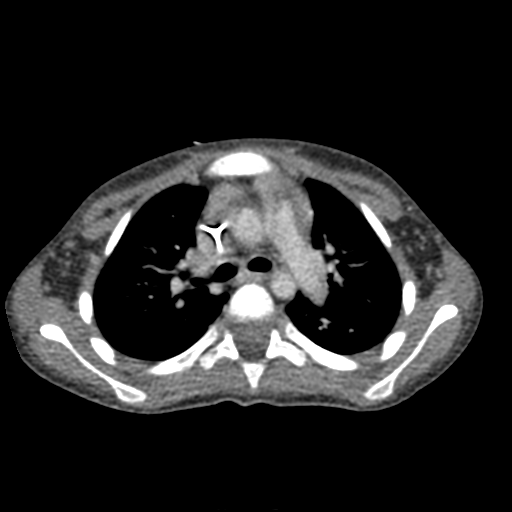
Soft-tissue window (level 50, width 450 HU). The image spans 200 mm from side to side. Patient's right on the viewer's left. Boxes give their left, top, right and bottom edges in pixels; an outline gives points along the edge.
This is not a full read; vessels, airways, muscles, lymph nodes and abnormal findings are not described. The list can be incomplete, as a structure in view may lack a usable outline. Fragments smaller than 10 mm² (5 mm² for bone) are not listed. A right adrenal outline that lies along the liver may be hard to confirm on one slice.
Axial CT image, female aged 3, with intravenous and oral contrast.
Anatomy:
Vertebral canal at left=236, top=326, right=266, bottom=355. Right lung: outline (180, 185) (201, 188) (207, 195) (192, 224) (195, 241) (171, 268) (153, 263) (141, 266) (167, 277) (169, 296) (174, 299) (173, 306) (177, 310) (186, 303) (183, 294) (199, 286) (193, 283) (194, 279) (199, 279) (199, 285) (213, 296) (224, 294) (227, 298) (201, 335) (182, 351) (163, 359) (135, 357) (117, 349) (100, 329) (94, 309) (96, 282) (128, 225) (142, 207) (161, 192). Left lung: outline (307, 180) (326, 184) (353, 205) (397, 272) (400, 300) (395, 320) (378, 342) (360, 351) (338, 353) (319, 345) (295, 325) (286, 311) (297, 295) (321, 308) (330, 294) (331, 283) (342, 287) (345, 281) (338, 268) (337, 247) (325, 234) (321, 247) (314, 246) (312, 241) (315, 212). The esophagus is at left=239, top=273, right=264, bottom=282. Bone: outline (44, 324) (53, 324) (59, 327) (75, 351) (98, 371) (122, 384) (141, 391) (145, 395) (145, 397) (141, 401) (126, 401) (121, 399) (116, 393) (115, 389) (107, 380) (87, 367) (68, 347) (59, 341) (44, 337) (40, 332) (40, 328); left=79, top=293, right=91, bottom=322; left=91, top=338, right=114, bottom=364; outline (127, 213) (129, 214) (129, 219) (127, 223) (110, 252) (106, 253) (105, 249) (114, 229) (122, 217); outline (212, 328) (214, 328) (217, 334) (215, 339) (198, 355) (191, 365) (186, 366) (179, 371) (165, 374) (156, 373) (153, 371) (153, 369) (160, 363) (185, 352) (199, 341); left=200, top=334, right=238, bottom=368; left=206, top=152, right=269, bottom=176; left=230, top=284, right=272, bottom=317; left=244, top=364, right=263, bottom=387; outline (274, 330) (278, 333) (280, 339) (283, 342) (293, 345) (303, 354) (305, 360) (301, 365) (295, 364) (283, 355) (276, 355) (273, 357) (268, 357) (266, 355) (271, 339) (271, 334); outline (289, 323) (300, 334) (317, 346) (334, 354) (343, 356) (353, 362) (354, 367) (352, 369) (347, 370) (336, 370) (329, 368) (314, 360) (309, 353) (286, 335) (286, 326); outline (362, 204) (365, 205) (373, 213) (385, 230) (390, 240) (389, 245) (387, 245) (381, 239) (365, 216) (362, 210); outline (444, 304) (451, 304) (455, 306) (457, 309) (456, 314) (453, 317) (440, 323) (432, 330) (425, 339) (419, 351) (398, 373) (393, 381) (391, 392) (389, 394) (384, 397) (377, 397) (374, 399) (367, 397) (365, 394) (371, 387) (392, 373) (412, 354) (419, 342) (424, 337) (436, 312); left=381, top=332, right=404, bottom=359; left=403, top=282, right=415, bottom=313. Body surface (skin): outline (230, 138) (301, 140) (336, 148) (370, 162) (388, 174) (415, 201) (467, 261) (481, 290) (479, 321) (464, 350) (436, 379) (394, 405) (371, 411) (223, 403) (167, 413) (132, 413) (79, 397) (41, 377) (24, 360) (6, 313) (6, 296) (22, 269) (80, 204) (111, 178) (147, 160) (194, 144).